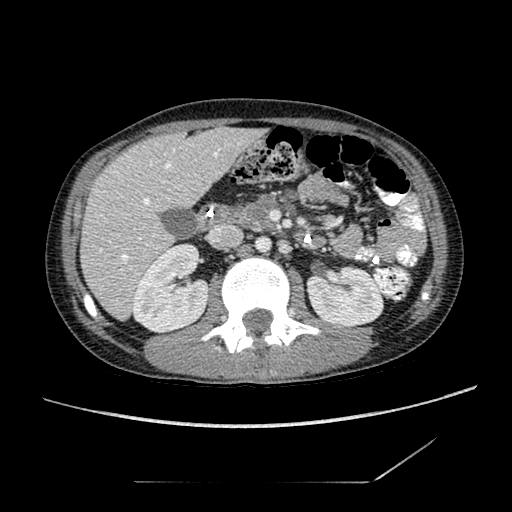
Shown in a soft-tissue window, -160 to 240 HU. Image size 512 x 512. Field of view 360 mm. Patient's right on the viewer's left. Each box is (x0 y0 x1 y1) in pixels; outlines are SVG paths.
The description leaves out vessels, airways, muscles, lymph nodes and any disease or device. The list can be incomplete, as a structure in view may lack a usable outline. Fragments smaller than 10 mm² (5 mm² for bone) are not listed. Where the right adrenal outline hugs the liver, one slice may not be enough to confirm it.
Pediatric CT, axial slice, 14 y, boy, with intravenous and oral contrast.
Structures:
[{"structure": "liver", "location": ["outline M219 126L270 129L245 147L193 206L169 207L159 214V221L175 241L152 259L135 286L129 316L122 321L118 319L96 298L86 282L80 262L82 225L93 181L112 160L144 140L181 132H186L188 138Z"]},
{"structure": "right kidney", "location": ["outline M181 244H190L197 250V263L189 278L193 282L202 279L206 283V304L194 322L176 329L155 332L134 318V294L143 275L156 259L166 250Z"]},
{"structure": "gallbladder", "location": ["(161 209 196 238)"]},
{"structure": "duodenum", "location": ["outline M207 203H220L241 208L254 217L277 226L281 229L284 236L281 237L273 235L233 223H219L205 230H201L198 226L197 213L198 209Z", "(293 233 326 249)"]},
{"structure": "large intestine", "location": ["outline M281 125L301 131L304 138V156L311 170L300 179L290 182L268 181L242 185L233 184L228 176L234 164L249 148Z", "(373 263 417 299)"]},
{"structure": "pancreas", "location": ["outline M267 193L273 194L277 205V207L269 210L267 215L269 221L254 215L239 206V204L249 202Z"]},
{"structure": "spinal canal", "location": ["(244 310 270 331)"]},
{"structure": "small intestine", "location": ["outline M318 133L350 134L369 140L394 158L405 171L421 203L427 233V248L416 264L408 261L369 264L337 255L330 248L329 240L354 222L362 229L363 243L374 245L377 242L376 222L391 216L396 210L394 205H386L382 201L362 165H344L357 192L346 207L310 203L284 208L279 203L276 192L296 187L317 170L306 156L305 145L312 135Z"]},
{"structure": "left kidney", "location": ["outline M347 265L365 270L373 279L383 300L380 315L362 325L340 326L324 321L315 312L308 295V278L311 276L326 277L329 270L340 271Z"]},
{"structure": "skeleton", "location": ["(84 295 96 315)", "outline M243 260L270 261L278 266L288 282V316L294 321L316 328L317 333H300L287 345L283 341L280 345L269 344L265 337L271 334L273 314L269 309L254 307L246 311L241 319L246 329L245 334L252 340L250 346L230 352L219 334L203 339L227 321L229 312L223 302L222 286L228 272Z", "(422 293 427 299)"]},
{"structure": "outer skin contour", "location": ["outline M217 98L293 100L344 110L396 133L430 161L445 184L457 213L463 243V269L449 312L425 342L394 361L345 375L301 383L222 387L156 379L117 369L93 355L74 336L52 300L45 263L50 217L68 172L91 147L152 114L180 104Z"]}]